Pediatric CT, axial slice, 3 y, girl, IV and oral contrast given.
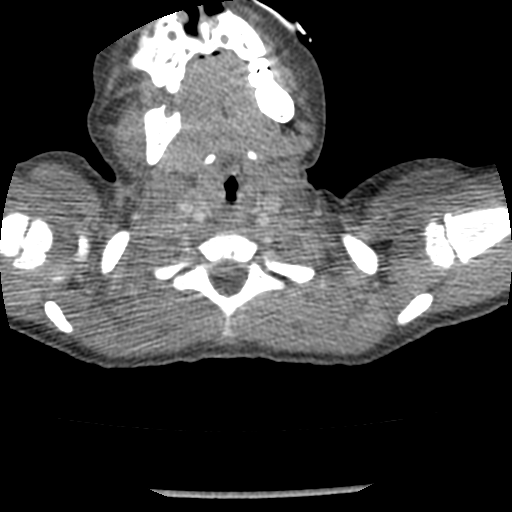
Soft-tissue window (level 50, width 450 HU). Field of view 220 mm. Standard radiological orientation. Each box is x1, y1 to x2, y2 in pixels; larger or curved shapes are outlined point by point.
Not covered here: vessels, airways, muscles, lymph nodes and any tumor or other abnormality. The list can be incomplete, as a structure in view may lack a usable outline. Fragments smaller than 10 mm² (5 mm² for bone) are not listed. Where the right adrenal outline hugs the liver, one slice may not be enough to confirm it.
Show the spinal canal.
At x1=208 y1=259 x2=246 y2=294.
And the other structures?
- Bones: x1=0 y1=213 x2=52 y2=269; x1=44 y1=301 x2=72 y2=332; x1=78 y1=236 x2=87 y2=257; outline [121, 231, 125, 231, 128, 233, 129, 238, 127, 244, 112, 269, 104, 273, 102, 271, 101, 262, 105, 247, 108, 241, 114, 235]; outline [228, 10, 254, 30, 266, 49, 262, 56, 273, 61, 267, 68, 278, 73, 273, 78, 287, 92, 294, 106, 294, 113, 287, 121, 278, 122, 260, 111, 253, 95, 255, 89, 247, 84, 249, 62, 232, 49, 219, 46, 208, 54, 195, 53, 186, 62, 180, 87, 174, 93, 164, 85, 156, 86, 145, 70, 132, 65, 142, 37, 152, 37, 158, 21, 176, 17, 186, 36, 202, 42, 202, 22, 212, 22, 211, 26, 215, 27, 217, 17]; x1=143 y1=105 x2=181 y2=164; x1=155 y1=262 x2=187 y2=279; outline [252, 263, 257, 264, 264, 273, 281, 282, 283, 286, 280, 289, 271, 289, 255, 295, 237, 307, 227, 317, 216, 303, 207, 296, 203, 294, 200, 295, 201, 293, 198, 290, 187, 288, 178, 289, 173, 285, 176, 277, 189, 272, 197, 266, 205, 265, 207, 266, 206, 272, 212, 287, 220, 295, 230, 297, 237, 294, 243, 287, 248, 278, 249, 266]; x1=199 y1=234 x2=256 y2=262; outline [265, 257, 270, 261, 311, 268, 314, 274, 307, 281, 298, 283, 286, 275, 269, 269, 265, 263]; outline [346, 235, 352, 236, 360, 240, 375, 254, 377, 259, 377, 266, 372, 274, 368, 274, 362, 271, 353, 261, 343, 241, 343, 238]; outline [422, 293, 427, 293, 432, 297, 429, 306, 420, 314, 410, 320, 404, 323, 400, 323, 398, 321, 398, 316, 417, 295]; outline [496, 207, 504, 207, 507, 211, 509, 232, 506, 236, 490, 246, 488, 250, 471, 257, 472, 260, 466, 263, 460, 261, 456, 255, 453, 263, 447, 268, 434, 265, 426, 252, 425, 232, 431, 222, 445, 228, 444, 216, 447, 213, 454, 216]
- Skin surface: outline [232, 0, 267, 1, 297, 28, 316, 62, 324, 90, 325, 130, 314, 176, 323, 187, 334, 191, 346, 190, 390, 166, 423, 158, 482, 166, 497, 177, 510, 204, 510, 297, 504, 303, 484, 315, 436, 330, 381, 358, 358, 365, 226, 358, 110, 368, 76, 359, 25, 335, 14, 326, 1, 305, 0, 228, 1, 205, 17, 170, 27, 160, 43, 153, 84, 153, 89, 149, 88, 113, 93, 72, 98, 58, 107, 48, 151, 23, 174, 16, 199, 16, 213, 10, 222, 1]